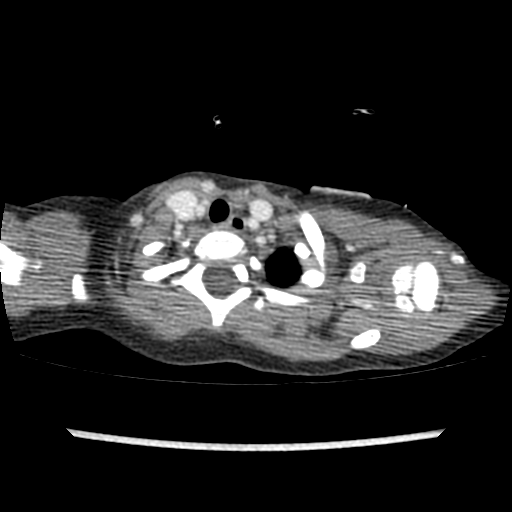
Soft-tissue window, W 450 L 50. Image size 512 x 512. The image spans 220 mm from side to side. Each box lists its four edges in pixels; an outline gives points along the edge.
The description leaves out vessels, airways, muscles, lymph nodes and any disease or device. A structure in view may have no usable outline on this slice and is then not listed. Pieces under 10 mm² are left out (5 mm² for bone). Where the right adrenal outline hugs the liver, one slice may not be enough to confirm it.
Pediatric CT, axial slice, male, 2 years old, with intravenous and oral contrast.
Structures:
Spinal canal: left=204, top=264, right=234, bottom=296
Esophagus: left=228, top=211, right=247, bottom=234
Left lung: left=266, top=249, right=299, bottom=285
Bones: left=0, top=243, right=26, bottom=285; left=72, top=274, right=86, bottom=299; outline (184, 258) (187, 258) (189, 260) (185, 268) (170, 273) (156, 282) (149, 282) (142, 276) (145, 270) (148, 270) (159, 265) (175, 262); left=143, top=241, right=163, bottom=256; outline (198, 263) (204, 266) (201, 281) (205, 290) (212, 297) (222, 300) (242, 287) (249, 288) (250, 290) (249, 295) (235, 305) (226, 314) (223, 321) (218, 326) (213, 325) (211, 312) (198, 297) (182, 285) (174, 284) (172, 282) (173, 280) (179, 279) (186, 274); left=195, top=231, right=245, bottom=259; left=233, top=264, right=248, bottom=282; left=251, top=258, right=259, bottom=269; left=256, top=300, right=262, bottom=307; left=262, top=288, right=307, bottom=305; left=294, top=242, right=310, bottom=259; outline (305, 212) (308, 213) (314, 219) (321, 232) (324, 242) (324, 279) (321, 284) (316, 287) (310, 287) (302, 281) (302, 276) (307, 270) (312, 268) (318, 271) (322, 270) (298, 219); left=350, top=262, right=365, bottom=282; left=351, top=329, right=380, bottom=348; left=392, top=262, right=438, bottom=312
Skin surface: outline (186, 172) (212, 172) (299, 187) (342, 188) (399, 204) (448, 237) (479, 267) (502, 282) (510, 293) (507, 308) (488, 333) (434, 363) (408, 369) (330, 376) (271, 374) (231, 364) (170, 365) (149, 359) (93, 330) (68, 330) (33, 337) (20, 335) (14, 330) (1, 305) (1, 213) (15, 206) (65, 195) (121, 196)